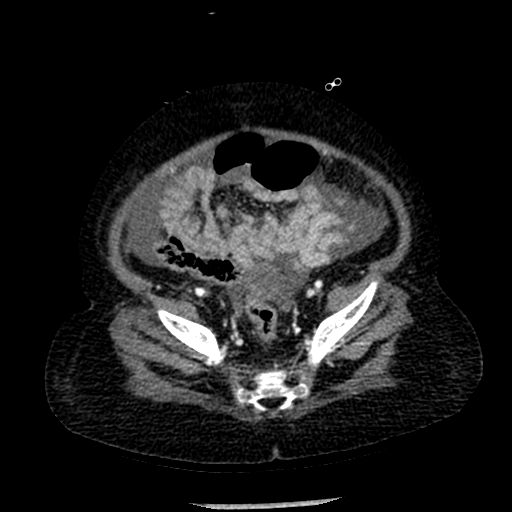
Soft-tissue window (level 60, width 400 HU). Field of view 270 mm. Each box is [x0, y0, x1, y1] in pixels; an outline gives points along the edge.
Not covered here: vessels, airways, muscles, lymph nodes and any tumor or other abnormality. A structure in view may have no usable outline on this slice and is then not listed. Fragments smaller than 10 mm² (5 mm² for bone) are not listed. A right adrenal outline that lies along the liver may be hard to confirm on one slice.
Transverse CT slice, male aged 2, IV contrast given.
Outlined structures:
- Small bowel: outline 241,130 261,132 269,141 278,138 306,141 321,152 316,184 327,194 336,196 343,193 352,200 343,211 357,223 352,251 347,256 313,268 305,278 292,270 285,254 277,255 272,262 259,262 246,272 230,255 195,251 181,234 167,233 158,215 159,197 165,181 193,165 205,168 215,143
- Large bowel: outline 170,234 181,236 186,246 198,254 227,256 233,259 243,269 244,273 241,282 235,286 220,285 207,280 198,280 187,271 176,273 159,265 152,245 165,240
- Bladder: [246, 264, 276, 292]
- Rectum: [244, 294, 277, 343]
- Bone: outline 160,310 164,310 207,328 215,338 217,347 222,356 221,359 216,363 213,361 208,363 208,357 205,354 200,353 184,343 164,325 158,313; outline 272,372 281,372 283,374 279,377 281,379 280,384 283,387 289,388 296,386 300,382 303,382 308,386 308,393 304,397 293,399 290,404 284,408 282,408 281,406 287,399 285,395 258,398 256,402 263,409 256,407 251,402 243,404 237,402 234,396 234,392 238,387 242,387 248,390 257,390 260,386 259,376; outline 372,282 376,283 375,289 365,311 334,344 331,350 328,351 319,361 313,363 310,360 311,344 307,342 310,342 314,338 315,332 320,324 325,319 357,299
- Body surface (skin): outline 244,81 284,82 332,96 374,127 417,178 439,233 441,283 471,323 482,356 481,372 475,386 459,409 447,418 418,431 352,451 256,465 202,465 139,455 97,443 73,432 53,411 44,385 46,358 58,328 83,302 78,236 88,200 103,169 133,129 166,103 197,89